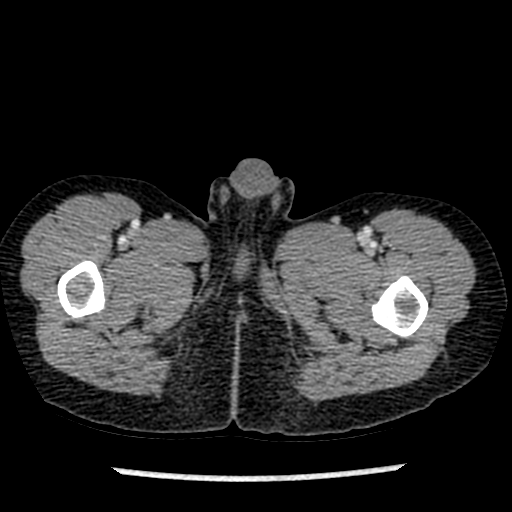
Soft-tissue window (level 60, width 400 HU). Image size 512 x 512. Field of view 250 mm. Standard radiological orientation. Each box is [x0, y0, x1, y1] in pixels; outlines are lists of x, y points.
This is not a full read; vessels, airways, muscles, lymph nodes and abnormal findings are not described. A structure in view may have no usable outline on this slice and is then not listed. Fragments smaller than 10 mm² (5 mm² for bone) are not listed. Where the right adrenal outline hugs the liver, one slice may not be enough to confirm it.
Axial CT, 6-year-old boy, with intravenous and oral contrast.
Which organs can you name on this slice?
Right proximal femur and left proximal femur.
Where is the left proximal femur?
At [371, 277, 427, 335].
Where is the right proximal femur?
At [58, 260, 103, 316].
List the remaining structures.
- Outer skin contour: outline 251,159 264,162 288,181 294,200 288,213 292,219 303,219 336,202 369,192 428,197 445,202 467,215 491,245 508,297 497,338 482,370 462,388 413,414 370,428 316,436 264,434 240,429 186,434 136,432 81,419 49,402 24,363 1,300 1,232 44,188 65,178 87,174 148,182 206,221 209,214 205,202 214,183 238,164